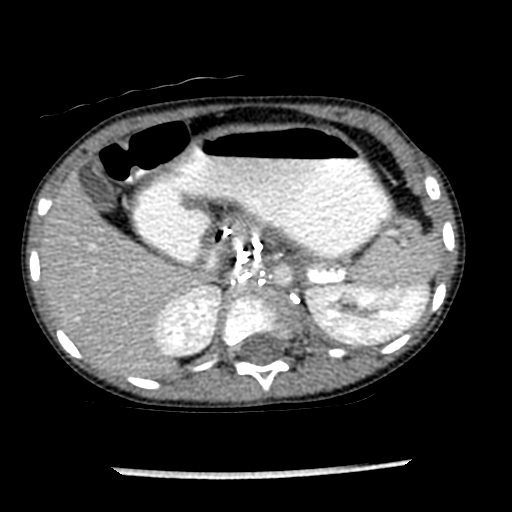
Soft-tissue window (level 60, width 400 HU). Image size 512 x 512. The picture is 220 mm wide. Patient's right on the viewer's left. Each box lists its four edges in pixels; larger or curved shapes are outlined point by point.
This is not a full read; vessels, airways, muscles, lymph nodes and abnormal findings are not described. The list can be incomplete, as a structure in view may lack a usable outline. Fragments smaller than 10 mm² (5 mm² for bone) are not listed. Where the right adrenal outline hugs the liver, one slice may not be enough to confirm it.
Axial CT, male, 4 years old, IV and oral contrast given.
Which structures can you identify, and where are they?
Spinal canal: outline (260, 333) (269, 334) (278, 338) (283, 346) (282, 354) (276, 360) (266, 365) (253, 364) (247, 361) (240, 353) (240, 348) (244, 341) (248, 337)
Liver: outline (76, 170) (89, 203) (115, 230) (163, 262) (218, 278) (184, 289) (162, 304) (155, 314) (152, 343) (165, 358) (176, 363) (181, 371) (177, 378) (120, 375) (96, 368) (48, 310) (42, 287) (41, 233) (63, 181); 33.0 cm²
Gallbladder: outline (96, 157) (99, 157) (102, 171) (113, 186) (115, 193) (114, 203) (112, 207) (107, 211) (102, 211) (96, 207) (86, 192) (79, 176) (80, 169) (86, 163); 2.3 cm²
Stomach: outline (287, 122) (326, 126) (346, 135) (356, 145) (393, 203) (392, 216) (368, 243) (342, 257) (320, 258) (299, 247) (266, 221) (245, 211) (237, 202) (191, 193) (182, 196) (181, 204) (204, 212) (208, 217) (208, 226) (200, 236) (192, 263) (174, 259) (138, 236) (132, 222) (131, 200) (143, 181) (174, 165) (199, 139) (212, 132) (239, 125); 44.4 cm²
Pancreas: outline (235, 212) (238, 212) (256, 220) (262, 226) (263, 233) (258, 237) (244, 237) (233, 227) (224, 226) (220, 222) (223, 218) (228, 217); left=389, top=216, right=421, bottom=235; 2.1 cm²
Duodenum: outline (216, 225) (220, 225) (222, 227) (222, 232) (227, 241) (227, 255) (225, 263) (221, 270) (218, 272) (206, 269) (199, 269) (197, 265) (204, 235) (213, 226); 2.0 cm²
Large intestine: outline (243, 105) (304, 108) (374, 130) (404, 162) (425, 202) (433, 227) (425, 232) (420, 217) (397, 212) (391, 193) (351, 134) (311, 119) (232, 122) (201, 134) (177, 159) (141, 178) (133, 186) (129, 218) (132, 233) (139, 243) (105, 216) (116, 205) (119, 189) (105, 171) (100, 155) (104, 145) (164, 120); outline (348, 258) (352, 258) (352, 262) (347, 268) (343, 280) (313, 283) (308, 278) (305, 267) (309, 262) (339, 262); 20.5 cm²
Right kidney: outline (206, 286) (216, 286) (221, 290) (209, 341) (202, 348) (189, 354) (169, 355) (164, 353) (155, 340) (155, 327) (162, 310) (166, 305) (186, 293); 6.3 cm²
Left kidney: outline (426, 281) (429, 282) (427, 299) (415, 321) (397, 335) (373, 344) (347, 342) (327, 333) (313, 317) (306, 297) (306, 291) (316, 286) (355, 284) (397, 289); 10.6 cm²
Bones: left=29, top=251, right=39, bottom=280; left=38, top=198, right=51, bottom=215; left=57, top=330, right=80, bottom=357; left=128, top=377, right=158, bottom=388; left=195, top=364, right=209, bottom=369; outline (246, 297) (248, 297) (250, 300) (261, 300) (261, 308) (265, 308) (273, 314) (271, 328) (254, 331) (231, 346) (224, 339) (224, 329) (228, 318) (227, 315) (230, 312) (233, 303) (240, 298) (243, 298) (244, 301); outline (277, 360) (280, 360) (285, 363) (288, 366) (288, 368) (285, 371) (278, 371) (273, 376) (271, 383) (267, 389) (264, 389) (257, 379) (251, 374) (239, 374) (236, 367) (236, 364) (240, 362) (247, 362) (257, 366) (265, 366); left=330, top=349, right=343, bottom=357; left=382, top=334, right=409, bottom=353; left=425, top=177, right=439, bottom=199; left=432, top=284, right=445, bottom=310; left=442, top=222, right=454, bottom=250
Skin surface: outline (290, 94) (346, 98) (380, 110) (445, 174) (461, 214) (465, 253) (456, 294) (439, 328) (414, 356) (382, 379) (352, 393) (321, 401) (204, 413) (136, 403) (108, 393) (86, 380) (50, 344) (34, 317) (24, 288) (22, 234) (31, 198) (43, 176) (87, 131) (106, 118) (133, 107) (211, 95)